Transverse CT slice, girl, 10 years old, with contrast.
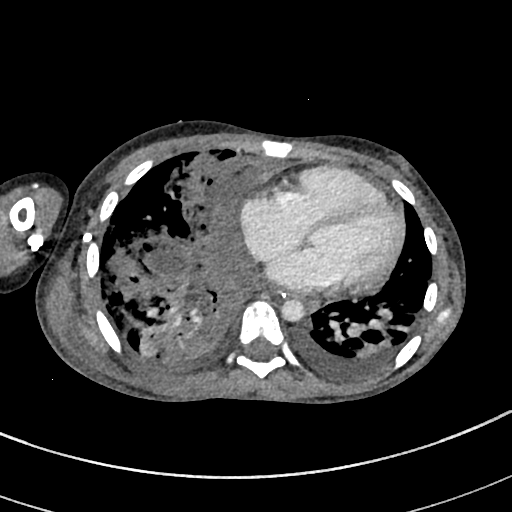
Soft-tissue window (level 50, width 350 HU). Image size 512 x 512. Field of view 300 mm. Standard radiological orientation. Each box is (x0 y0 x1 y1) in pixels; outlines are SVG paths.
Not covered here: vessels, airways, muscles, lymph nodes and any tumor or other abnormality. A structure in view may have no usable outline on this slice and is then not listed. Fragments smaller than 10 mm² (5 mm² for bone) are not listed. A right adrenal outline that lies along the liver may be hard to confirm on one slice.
Anatomy:
Right lung at outline M172 159H175L177 164L172 167L163 183L162 193L179 204V213L184 222V233H172L166 221L157 224L154 218L146 213L141 218L147 223L146 225L131 229L120 237L115 235L116 224L112 221V217L116 207L123 200L130 198V191L143 176L153 168Z. Heart: outline M320 166L347 168L369 176L386 188L403 209L401 248L387 280L375 293L339 299L303 295L266 279L248 252L240 226V212L247 199L281 174Z. Spinal canal at (248 338 274 360). Esophagus at (273 287 297 303). Left lung at outline M314 331L319 332L323 337V340L329 344L331 343L340 347L345 346L347 353H335L327 349L313 337L312 333Z; outline M408 206L413 209L419 220V225L423 230V240L431 260V272L425 280L423 300L414 311H402L401 309L405 306V303L400 299L392 303L387 301L372 302L390 281L404 249L408 227L406 221V208Z; (399 316 410 323). Left nipple region at outline M394 154L400 155L406 161L414 173V177L412 179L405 177L390 162L389 158Z. Bones at (9 197 34 231); (86 244 98 276); outline M99 311L104 315L117 336L119 341V351L115 350L103 336L99 328L96 316Z; (100 192 117 220); (126 161 151 184); (228 355 232 361); outline M239 356H243L253 362L259 363H267L275 357H280L285 362L283 365L275 367L263 377H260L249 368L239 364L237 362Z; (240 302 283 344); (263 141 291 157); (283 344 297 364); (393 180 414 203); outline M416 336H419L420 338V342L416 350L403 364L397 367L396 358L398 354L407 343Z; (424 228 436 253); (424 284 437 310); (439 311 448 319). The skin surface is at outline M186 120L224 122L286 136H354L381 144L401 155L441 203L455 228L463 253V310L453 331L435 355L414 374L381 393L334 403L250 399L159 401L110 389L69 366L55 352L42 331L33 292L23 287L1 293V182L22 174L43 172L75 185L128 140L159 126Z.